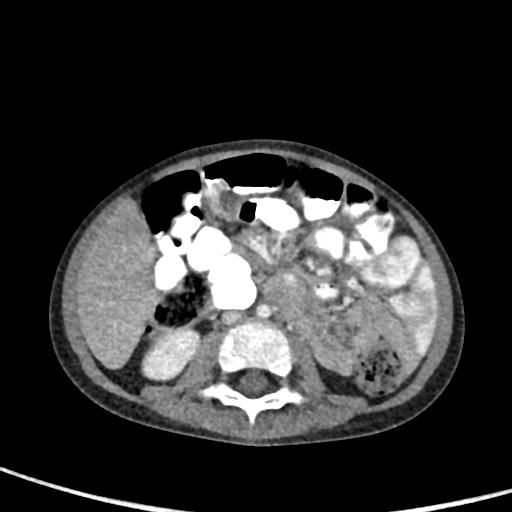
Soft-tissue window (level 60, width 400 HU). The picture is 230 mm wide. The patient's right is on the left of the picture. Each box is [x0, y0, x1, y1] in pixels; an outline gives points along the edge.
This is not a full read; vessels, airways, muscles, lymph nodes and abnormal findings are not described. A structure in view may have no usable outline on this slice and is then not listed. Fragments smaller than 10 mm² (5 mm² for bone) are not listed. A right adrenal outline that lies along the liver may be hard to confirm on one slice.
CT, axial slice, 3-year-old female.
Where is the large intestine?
Outline 191,270 202,274 207,281 210,296 209,309 190,327 169,329 149,343 144,339 143,332 155,299 175,287; [353, 344, 403, 396].
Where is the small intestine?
Outline 258,151 290,156 365,186 394,208 398,216 394,232 415,239 433,275 437,322 427,351 408,377 405,378 399,352 389,343 367,347 355,361 350,376 329,371 317,361 303,335 274,306 260,303 246,309 216,309 212,304 208,279 196,269 189,269 174,286 154,294 150,248 136,200 138,193 152,181 172,172.
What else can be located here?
Liver: outline 128,199 135,205 147,245 152,296 145,324 132,352 122,366 113,369 97,358 82,331 77,312 77,282 84,255 100,226
Right kidney: [142, 329, 200, 381]
Bones: outline 222,384 250,399 257,399 284,388 298,394 300,396 300,399 297,402 288,401 279,407 262,409 255,415 253,419 251,419 242,408 236,405 228,405 217,397 207,395 205,393 205,390 207,388; outline 245,324 259,324 278,331 284,337 289,351 290,364 289,370 285,374 280,375 266,367 256,365 246,365 233,371 227,371 222,367 220,349 225,338 233,329
Skin surface: outline 236,142 295,142 334,154 395,190 424,217 439,238 461,291 463,344 457,366 445,388 413,418 385,431 349,439 299,445 235,445 155,429 120,417 87,397 62,368 50,335 50,292 62,253 85,216 118,186 168,158 202,146